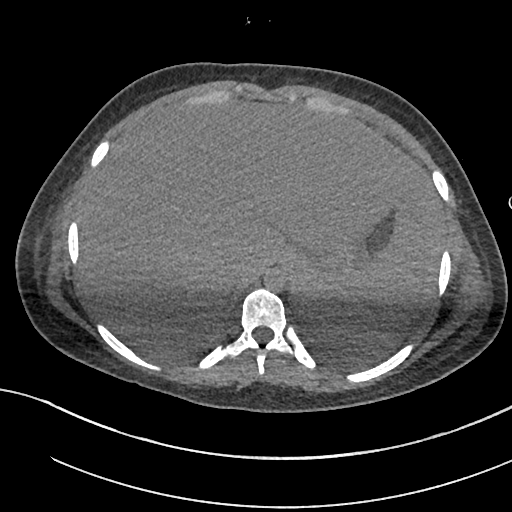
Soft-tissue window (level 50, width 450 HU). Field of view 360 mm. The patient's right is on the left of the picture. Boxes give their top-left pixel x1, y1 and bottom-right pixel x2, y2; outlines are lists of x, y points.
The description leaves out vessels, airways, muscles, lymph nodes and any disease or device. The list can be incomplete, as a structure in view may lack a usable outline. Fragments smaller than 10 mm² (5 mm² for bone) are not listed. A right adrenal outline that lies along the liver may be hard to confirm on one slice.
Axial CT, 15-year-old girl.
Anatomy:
| Organ or tissue | Where |
|---|---|
| Liver | outline [238, 102, 288, 105, 352, 120, 409, 157, 426, 174, 432, 187, 408, 191, 365, 234, 305, 238, 245, 287, 226, 334, 213, 348, 188, 364, 160, 365, 142, 357, 111, 332, 90, 312, 78, 292, 75, 272, 79, 255, 79, 199, 91, 175, 111, 149, 144, 122, 170, 110] |
| Spinal canal | x1=252 y1=326 x2=273 y2=343 |
| Spleen | outline [419, 189, 431, 189, 438, 194, 447, 224, 431, 304, 415, 330, 393, 355, 361, 371, 335, 369, 312, 350, 294, 316, 292, 288, 296, 260, 309, 259, 321, 272, 333, 278, 357, 273, 382, 251, 398, 209, 410, 193] |
| Stomach | x1=297 y1=236 x2=370 y2=276 |
| Bones | x1=68 y1=223 x2=78 y2=262; outline [104, 142, 107, 143, 108, 149, 105, 155, 94, 166, 92, 165, 92, 157, 94, 152, 98, 146]; outline [99, 326, 105, 328, 141, 360, 147, 364, 157, 367, 158, 369, 153, 369, 138, 364, 116, 351, 102, 337, 98, 329]; x1=189 y1=92 x2=225 y2=103; outline [260, 289, 272, 293, 281, 301, 285, 318, 285, 325, 281, 335, 291, 352, 275, 348, 268, 350, 265, 353, 262, 373, 258, 369, 258, 354, 256, 349, 252, 347, 247, 347, 235, 355, 228, 353, 207, 368, 200, 367, 201, 361, 217, 347, 219, 346, 224, 350, 241, 336, 244, 331, 241, 316, 244, 301, 251, 293] with a hole [260, 323, 269, 325, 274, 331, 274, 338, 266, 345, 264, 350, 257, 345, 251, 336, 251, 330]; x1=236 y1=85 x2=241 y2=91; outline [289, 328, 293, 330, 304, 349, 313, 360, 315, 364, 312, 368, 307, 367, 300, 362, 295, 356, 294, 351, 296, 346, 287, 335]; x1=290 y1=95 x2=296 y2=103; outline [317, 98, 321, 99, 328, 105, 337, 107, 341, 106, 345, 109, 345, 112, 323, 112, 318, 108, 312, 108, 309, 105, 309, 102, 310, 100]; outline [407, 346, 411, 347, 409, 353, 401, 362, 393, 368, 375, 377, 363, 381, 352, 381, 348, 378, 348, 376, 352, 374, 364, 372, 378, 366]; outline [435, 171, 439, 172, 442, 175, 447, 184, 448, 198, 446, 200, 442, 197, 433, 181, 432, 176]; x1=438 y1=252 x2=450 y2=293 |
| Skin surface | outline [190, 62, 255, 62, 333, 70, 374, 82, 414, 106, 455, 155, 497, 243, 510, 286, 510, 299, 493, 340, 456, 371, 410, 393, 367, 405, 310, 413, 256, 413, 197, 405, 97, 371, 71, 359, 49, 343, 36, 330, 24, 308, 14, 265, 20, 231, 38, 191, 76, 137, 113, 96, 151, 72] |